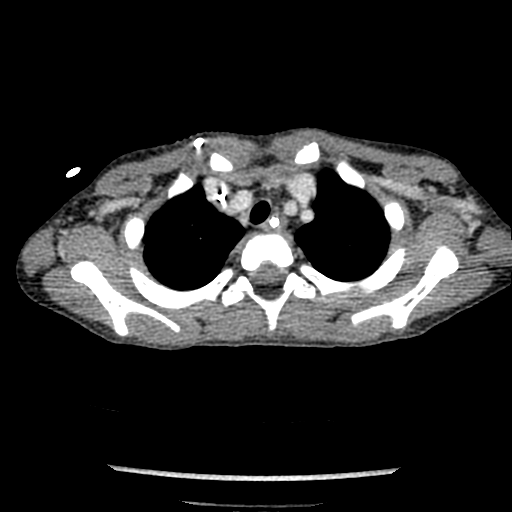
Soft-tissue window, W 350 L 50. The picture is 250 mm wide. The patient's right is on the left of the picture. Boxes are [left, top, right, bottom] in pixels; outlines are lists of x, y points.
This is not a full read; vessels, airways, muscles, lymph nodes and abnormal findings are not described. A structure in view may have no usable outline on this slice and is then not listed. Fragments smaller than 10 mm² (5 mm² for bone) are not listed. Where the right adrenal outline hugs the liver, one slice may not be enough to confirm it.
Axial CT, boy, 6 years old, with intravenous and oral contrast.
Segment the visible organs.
| Structure | Location |
|---|---|
| Spinal canal | [252, 263, 284, 297] |
| Right lung | outline 197,186 203,191 205,200 218,213 237,222 243,233 211,280 192,289 179,289 162,282 150,270 144,258 146,228 152,217 173,198 |
| Left lung | outline 324,172 332,172 344,183 364,192 377,205 387,225 389,238 383,257 368,275 358,279 343,281 325,275 312,264 296,240 296,233 316,217 314,204 318,181 |
| Esophagus | [267, 214, 284, 230] |
| Bones | outline 86,261 92,263 100,271 108,284 120,295 161,314 177,325 179,330 176,331 172,329 161,320 149,314 128,311 124,316 127,333 124,335 119,334 115,330 109,312 98,297 88,286 76,281 72,277 70,272 72,268 76,264; [124, 219, 143, 247]; outline 132,269 136,269 153,282 176,292 190,292 197,290 207,285 225,270 231,270 232,274 214,299 202,298 188,305 176,308 163,307 146,298 133,281 131,275; [168, 174, 192, 196]; [210, 153, 232, 171]; outline 291,273 294,273 303,279 308,285 312,286 314,288 315,295 313,297 304,298 298,297 293,292 291,292 279,310 275,321 275,326 272,329 270,328 266,311 251,297 246,290 244,289 240,291 242,293 242,298 236,302 227,305 222,302 223,293 230,286 235,285 238,278 243,276 251,285 251,291 254,295 264,302 274,303 283,295 285,291 284,284 287,277; [241, 234, 292, 270]; [295, 142, 319, 163]; outline 303,266 308,266 325,277 336,282 342,283 345,286 340,290 322,294 318,287 302,273 301,268; [338, 163, 364, 186]; outline 441,247 451,251 458,262 458,267 446,277 441,278 426,296 412,308 403,326 399,328 394,327 394,319 389,313 378,314 355,323 352,321 353,315 372,307 389,303 412,290 419,283 425,274 430,260; outline 398,249 402,250 404,253 402,264 398,271 394,277 385,285 373,289 372,286 366,281; [384, 203, 403, 228] |
| Skin surface | outline 290,128 321,128 359,138 407,144 448,160 510,223 510,286 424,333 365,347 251,345 150,349 123,345 91,333 38,304 24,292 16,266 25,242 69,198 119,156 200,132 219,130 257,135 |